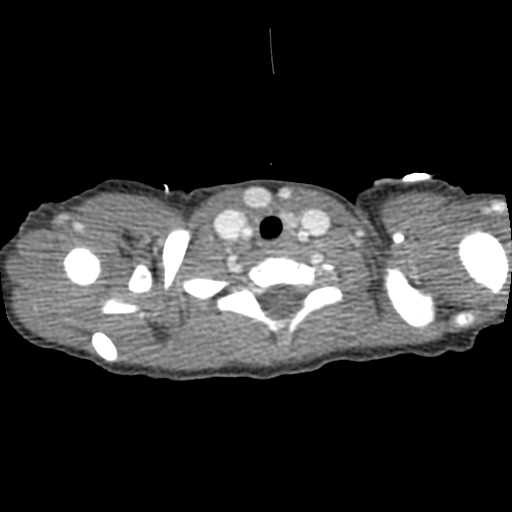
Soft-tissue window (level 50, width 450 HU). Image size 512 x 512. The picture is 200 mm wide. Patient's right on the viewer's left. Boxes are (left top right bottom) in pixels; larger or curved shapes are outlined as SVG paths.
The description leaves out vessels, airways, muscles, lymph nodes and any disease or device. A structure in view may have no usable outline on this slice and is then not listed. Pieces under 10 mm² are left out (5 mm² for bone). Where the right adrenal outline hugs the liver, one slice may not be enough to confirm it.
Axial CT image, male, younger than 2 years, with intravenous and oral contrast.
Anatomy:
| Structure | Location |
|---|---|
| Spinal canal | (265 286 302 316) |
| Esophagus | (267 241 294 254) |
| Bones | (64 247 100 285); (92 332 116 360); (102 299 137 313); (128 265 151 292); (163 229 189 288); (183 278 227 298); outline M243 289H246L253 294L259 308L267 318L275 322H279L282 325L274 330L271 329L263 321L257 320L255 318L231 310H222L218 307V300L232 294L235 291H241Z; (249 258 315 288); outline M327 286L337 288L341 293V298L333 303L325 304L313 309L291 331V321L297 313L304 307V300L307 296L314 290Z; outline M389 269H397L412 288L421 294L430 297L432 302V319L425 325L414 326L408 323L394 307L386 285Z; (456 314 472 324); (459 234 508 292) |
| Skin surface | outline M407 174L434 176L468 190L493 195L510 205L507 210L511 229V282L507 303L510 307L474 342L459 351L338 362L270 378L164 380L115 373L33 343L14 327L1 307V303H5L0 272L1 242L37 208L103 182L131 180L169 188H194L274 179L353 193L379 180Z |